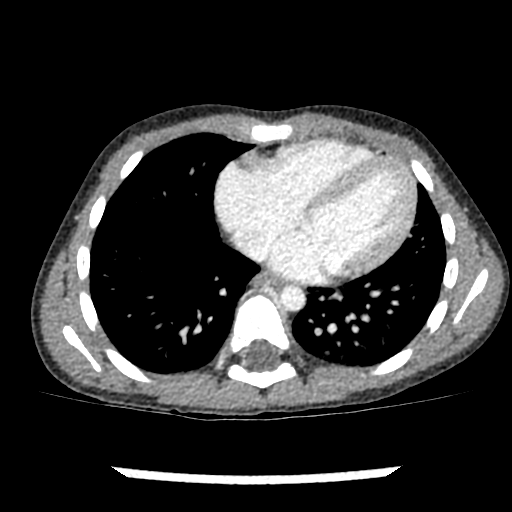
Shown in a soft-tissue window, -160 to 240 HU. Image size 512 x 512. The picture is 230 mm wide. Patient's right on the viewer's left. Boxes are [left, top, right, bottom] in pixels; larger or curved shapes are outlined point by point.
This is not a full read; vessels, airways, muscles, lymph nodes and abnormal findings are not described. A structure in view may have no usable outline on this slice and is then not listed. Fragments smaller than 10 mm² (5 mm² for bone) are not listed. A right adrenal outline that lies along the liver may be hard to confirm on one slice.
Pediatric CT, axial slice, 5-year-old female, with intravenous contrast.
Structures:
- Vertebral canal: [246, 340, 276, 371]
- Right lung: outline 193,134 216,134 248,147 218,171 211,192 211,219 221,243 251,261 258,269 233,300 227,334 208,361 191,368 182,361 177,369 154,371 129,359 106,332 90,288 92,247 108,203 142,160 161,146 with a hole 222,285 228,290 226,298 217,296 217,289 with a hole 197,307 205,317 213,312 214,320 209,328 205,325 200,334 189,338 189,345 184,350 175,333 187,320 194,319; area 51.4 cm²
- Left lung: outline 419,188 425,191 439,219 443,237 445,263 437,298 421,326 405,340 375,330 373,333 378,341 365,341 360,332 372,326 373,302 385,292 399,292 402,289 400,279 376,287 368,280 361,287 367,297 362,304 347,297 346,286 384,265 414,236 413,230 420,224 416,220 with a hole 392,297 397,297 411,310 400,308 397,310 398,316 385,315 383,310; area 12.9 cm²
- Heart: outline 316,139 359,144 392,154 408,168 416,183 415,215 398,248 375,268 332,286 293,281 243,254 235,247 230,234 221,227 214,208 218,177 234,159 257,148; area 46.9 cm²
- Esophagus: [251, 271, 281, 287]
- Bone: outline 64,326 69,326 75,332 84,347 99,365 99,371 97,371 93,367 90,361 76,347 68,342 62,331; [76, 246, 89, 279]; [79, 292, 97, 330]; [89, 196, 105, 227]; outline 109,349 118,353 137,368 149,381 136,380 121,372 108,357 106,351; [120, 151, 142, 177]; outline 283,363 288,363 294,369 295,374 291,377 274,382 265,387 259,387 233,379 228,374 230,368 233,365 240,366 248,373 260,373 264,371 271,372 277,369; [231, 295, 288, 351]; [251, 125, 291, 141]; [373, 349, 411, 374]; [411, 160, 432, 190]; [427, 300, 447, 332]; [441, 214, 455, 243]; [443, 258, 458, 288]; outline 483,269 487,271 487,279 485,285 482,290 467,305 460,319 456,323 454,323 454,318 465,301 473,283
- Body surface (skin): outline 208,104 262,110 311,105 350,106 390,116 420,132 459,179 510,262 510,300 485,341 456,365 391,397 358,405 289,413 221,416 127,409 84,396 56,379 44,364 34,340 32,297 45,256 86,175 105,147 133,124 169,110